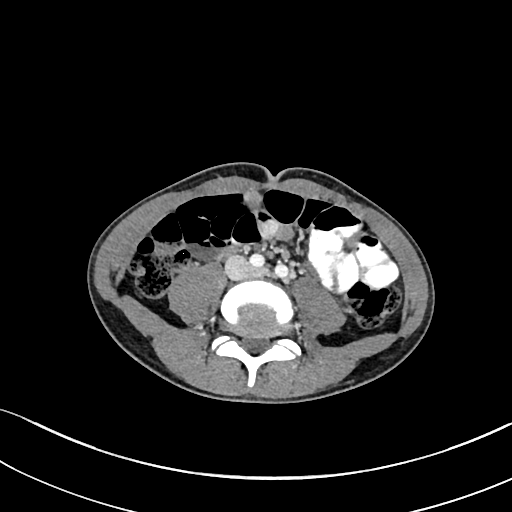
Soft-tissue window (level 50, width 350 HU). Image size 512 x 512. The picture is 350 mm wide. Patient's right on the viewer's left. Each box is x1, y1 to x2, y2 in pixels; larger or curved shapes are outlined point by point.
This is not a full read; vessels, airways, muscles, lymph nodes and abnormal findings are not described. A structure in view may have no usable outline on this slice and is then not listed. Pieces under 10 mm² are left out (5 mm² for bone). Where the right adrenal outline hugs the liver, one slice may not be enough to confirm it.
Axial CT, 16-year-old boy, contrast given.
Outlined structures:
[{"structure": "small intestine", "location": ["outline [263, 188, 283, 189, 350, 209, 392, 257, 399, 271, 397, 278, 378, 287, 358, 279, 338, 299, 305, 267, 308, 236, 299, 227, 295, 228, 289, 240, 254, 243, 222, 262, 198, 260, 184, 242, 174, 210, 176, 206, 198, 195]"]},
{"structure": "large intestine", "location": ["outline [172, 210, 181, 230, 182, 242, 192, 255, 192, 262, 189, 268, 180, 271, 175, 276, 162, 297, 148, 299, 135, 288, 134, 276, 127, 271, 127, 267, 140, 240, 167, 212]", "x1=343 y1=280 x2=402 y2=329"]},
{"structure": "bones", "location": ["outline [221, 336, 227, 336, 229, 338, 227, 340, 228, 341, 234, 341, 246, 353, 255, 358, 276, 345, 278, 341, 282, 339, 289, 339, 294, 342, 299, 347, 300, 354, 298, 355, 293, 351, 292, 353, 295, 356, 292, 359, 270, 360, 260, 364, 256, 370, 253, 385, 249, 386, 249, 373, 246, 365, 235, 357, 219, 355, 216, 351, 221, 345, 220, 344, 212, 348, 212, 343, 214, 340]", "outline [249, 281, 268, 282, 281, 289, 291, 304, 291, 317, 285, 323, 280, 323, 276, 317, 276, 312, 272, 307, 264, 303, 246, 302, 237, 307, 238, 317, 236, 322, 229, 322, 222, 313, 222, 301, 230, 289, 238, 284]"]},
{"structure": "skin surface", "location": ["outline [233, 162, 249, 162, 274, 172, 308, 168, 328, 174, 387, 212, 413, 238, 429, 267, 435, 300, 423, 337, 398, 365, 368, 383, 319, 399, 295, 403, 224, 401, 187, 391, 161, 378, 133, 359, 110, 336, 94, 309, 87, 282, 88, 261, 99, 236, 120, 214, 147, 196, 207, 168]"]}]